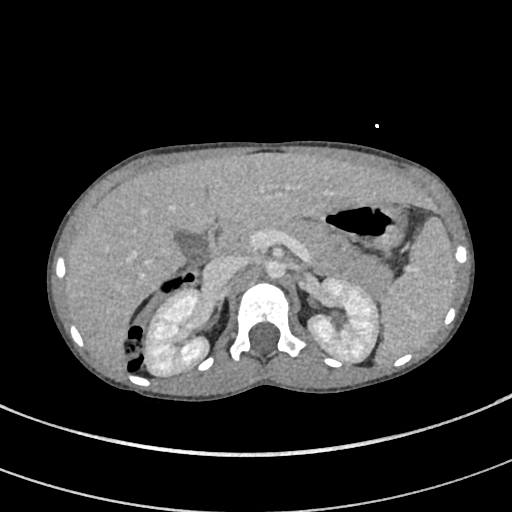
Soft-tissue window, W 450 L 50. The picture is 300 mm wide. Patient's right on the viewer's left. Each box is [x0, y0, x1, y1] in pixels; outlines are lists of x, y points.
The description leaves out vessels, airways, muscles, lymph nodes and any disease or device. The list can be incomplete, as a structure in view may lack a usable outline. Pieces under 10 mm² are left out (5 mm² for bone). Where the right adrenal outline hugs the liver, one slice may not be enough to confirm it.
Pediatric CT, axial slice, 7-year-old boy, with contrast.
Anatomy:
Spinal canal: [250, 323, 278, 350]. Liver at outline 264,153 322,156 376,168 418,187 434,201 439,211 404,202 366,201 336,207 315,216 221,218 202,231 176,226 170,230 169,236 185,262 156,284 132,310 122,339 125,369 115,370 98,361 76,327 66,292 69,251 90,213 117,187 146,172 186,162. Gallbladder at [171, 228, 210, 264]. Spleen at outline 430,216 441,221 453,257 455,284 449,309 426,344 410,353 377,363 375,354 383,337 383,298 410,269 412,244. The stomach is at outline 368,203 389,204 403,213 406,219 406,230 397,243 390,246 373,245 328,226 320,218 321,215 333,210. Pancreas at outline 252,217 281,217 309,222 313,226 311,238 307,243 302,243 282,230 263,228 255,231 250,237 250,242 258,248 257,253 251,255 224,253 222,245 230,223 235,220; outline 363,255 372,256 379,260 390,271 389,283 379,301 376,301 364,288 355,282 330,274 331,270 339,268 353,258. Duodenum at [209, 220, 227, 256]. Small intestine: outline 318,223 323,224 331,232 344,236 351,244 357,246 361,250 361,253 352,257 343,264 331,268 325,275 319,275 312,270 312,260 307,247 312,239 315,226. The large intestine is at outline 188,266 195,266 198,269 195,283 188,284 170,294 155,307 146,323 144,331 144,366 139,371 129,373 124,356 124,337 134,310 156,286 173,274 182,272. The right kidney is at outline 186,289 195,289 207,294 211,299 212,308 209,317 202,324 193,327 187,337 173,345 180,348 189,340 200,336 207,340 208,351 198,363 184,371 168,376 154,375 148,370 145,357 151,319 167,299. Left kidney: outline 327,278 338,278 357,285 375,305 378,315 377,338 369,354 361,361 345,362 330,355 317,343 308,328 308,320 316,314 323,314 336,330 340,330 344,324 348,323 345,309 322,295 320,286. The skeleton is at [56, 258, 65, 277]; [70, 326, 82, 345]; [129, 376, 149, 385]; [198, 358, 213, 370]; outline 260,283 275,286 283,293 288,305 287,322 290,333 305,344 295,356 278,349 280,330 275,324 265,318 255,323 248,330 249,349 241,351 237,360 232,357 230,349 238,334 238,313 242,297 252,286; [324, 358, 341, 367]; [394, 354, 411, 366]; [445, 309, 454, 324]; [455, 246, 466, 262]. The outer skin contour is at outline 299,140 344,142 390,152 425,167 451,191 469,228 474,277 465,315 447,343 425,362 398,377 337,393 310,393 264,385 219,399 172,401 115,387 90,371 63,339 50,310 46,287 50,248 73,203 107,170 145,150 207,142.